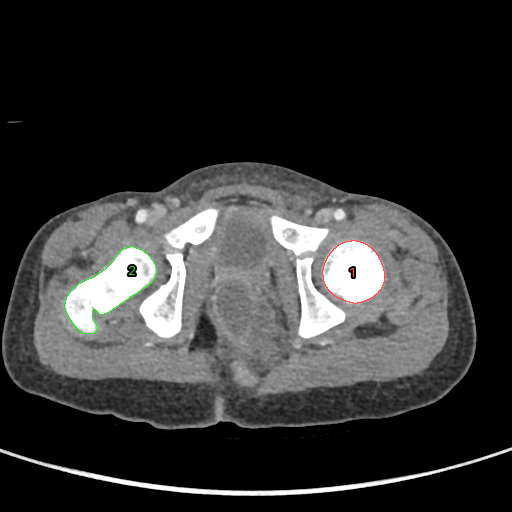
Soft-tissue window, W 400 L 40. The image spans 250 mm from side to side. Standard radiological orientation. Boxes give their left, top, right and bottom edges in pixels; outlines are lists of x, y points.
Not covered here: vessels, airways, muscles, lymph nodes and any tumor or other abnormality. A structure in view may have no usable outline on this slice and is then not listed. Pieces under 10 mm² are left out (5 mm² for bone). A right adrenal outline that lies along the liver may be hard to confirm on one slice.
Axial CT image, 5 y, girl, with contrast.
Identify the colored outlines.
1: left femoral head
2: right proximal femur
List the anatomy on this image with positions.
Urinary bladder: outline (235, 207) (247, 207) (255, 210) (263, 217) (269, 229) (270, 248) (267, 258) (259, 267) (252, 270) (233, 271) (226, 269) (219, 264) (216, 258) (215, 242) (218, 221) (225, 212)
Rectum: outline (232, 277) (245, 278) (253, 282) (261, 290) (267, 302) (268, 331) (263, 342) (255, 348) (246, 350) (236, 348) (220, 328) (212, 309) (211, 298) (214, 289) (221, 282)
Right proximal femur: outline (129, 246) (139, 248) (150, 256) (156, 267) (154, 279) (109, 312) (99, 314) (94, 309) (92, 317) (97, 330) (94, 333) (82, 333) (73, 325) (65, 311) (66, 296) (78, 283) (100, 272) (121, 249)
Left femoral head: outline (351, 240) (363, 242) (376, 252) (385, 276) (378, 293) (357, 303) (345, 301) (333, 295) (325, 286) (322, 275) (324, 262) (333, 248) (342, 242)
Other bones: outline (175, 253) (181, 256) (185, 268) (185, 280) (181, 300) (181, 326) (173, 335) (163, 337) (147, 325) (140, 311) (140, 307) (149, 296) (170, 279) (172, 267) (168, 256); outline (205, 210) (214, 210) (216, 213) (216, 217) (213, 229) (203, 241) (199, 243) (187, 242) (181, 247) (175, 247) (168, 241) (167, 236) (169, 233); left=272, top=217, right=326, bottom=254; outline (304, 258) (309, 258) (311, 260) (310, 274) (315, 289) (344, 314) (342, 321) (321, 333) (310, 337) (304, 337) (300, 334) (302, 306) (298, 288) (296, 263) (298, 260)
Outer skin contour: outline (230, 162) (278, 165) (343, 190) (389, 200) (421, 217) (442, 237) (461, 270) (475, 320) (475, 349) (471, 363) (447, 394) (429, 405) (398, 415) (335, 425) (247, 429) (222, 424) (168, 431) (80, 411) (31, 395) (16, 385) (1, 366) (1, 316) (22, 256) (37, 231) (54, 216) (80, 204) (118, 192) (158, 189) (199, 168)